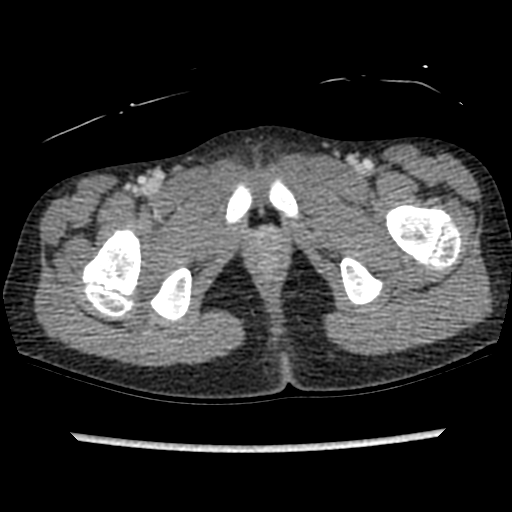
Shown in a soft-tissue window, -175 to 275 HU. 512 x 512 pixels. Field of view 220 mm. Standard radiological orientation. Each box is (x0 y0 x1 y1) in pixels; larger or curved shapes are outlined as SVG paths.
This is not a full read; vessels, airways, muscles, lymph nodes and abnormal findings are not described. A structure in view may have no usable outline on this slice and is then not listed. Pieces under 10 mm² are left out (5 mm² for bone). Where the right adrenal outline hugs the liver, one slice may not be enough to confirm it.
Transverse CT slice, girl, 4 years old, IV and oral contrast given.
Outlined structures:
Rectum at (242 225 287 265); 2.9 cm². Right proximal femur at outline M120 230H129L136 235L140 247V264L135 288L131 295H125L116 290L113 292L128 300L131 309L122 314H111L96 307L85 294V288L89 284L103 290L106 289L96 282L90 281L83 273L108 239Z; 6.3 cm². The left proximal femur is at outline M398 206L440 210L450 218L459 235V252L450 267L444 270L433 269L398 245L386 224L389 212Z; 6.4 cm². Other bones: (150 267 191 320); (226 185 251 222); (270 180 297 216); (340 257 382 304). The skin surface is at outline M267 125L348 140L434 138L456 145L474 156L492 177L510 214L511 271L507 299L510 304L494 339L480 351L461 360L384 385L332 392L285 391L225 400L170 397L119 387L41 362L20 348L1 302V282L24 223L45 192L83 172L171 156L226 132Z.